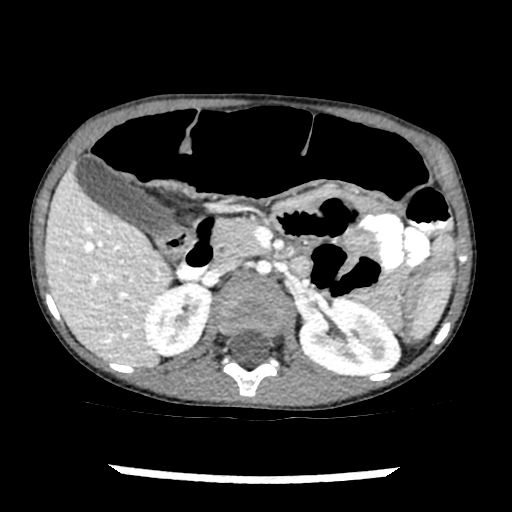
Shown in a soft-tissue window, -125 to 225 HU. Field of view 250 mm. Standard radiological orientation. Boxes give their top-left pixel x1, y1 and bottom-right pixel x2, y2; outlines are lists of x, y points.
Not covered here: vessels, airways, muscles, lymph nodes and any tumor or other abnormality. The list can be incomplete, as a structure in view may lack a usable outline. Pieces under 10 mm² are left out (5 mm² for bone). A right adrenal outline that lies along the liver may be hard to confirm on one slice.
CT, axial slice, 6-year-old boy, IV contrast given.
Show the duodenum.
Outline [206, 214, 212, 214, 215, 216, 215, 224, 212, 233, 215, 257, 211, 265, 198, 280, 184, 281, 177, 276, 178, 266, 192, 242, 196, 221, 201, 216]; x1=289 y1=255 x2=309 y2=276.
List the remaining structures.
Spinal canal: outline [248, 329, 259, 332, 264, 336, 267, 341, 267, 353, 264, 358, 256, 363, 244, 363, 238, 360, 232, 351, 232, 341, 234, 337, 238, 333]
Liver: outline [71, 164, 71, 177, 80, 193, 103, 212, 142, 233, 173, 272, 172, 282, 151, 302, 142, 322, 144, 341, 159, 357, 155, 365, 120, 363, 95, 353, 74, 335, 56, 306, 46, 270, 46, 236, 54, 194]
Gallbladder: outline [84, 155, 98, 159, 165, 207, 175, 219, 175, 231, 169, 236, 157, 237, 119, 219, 91, 201, 77, 186, 72, 173, 75, 162]
Spleen: outline [436, 269, 446, 270, 450, 275, 451, 288, 449, 296, 432, 329, 424, 337, 414, 339, 411, 337, 410, 332, 416, 298, 424, 278, 427, 274]
Pancreas: outline [220, 218, 246, 218, 251, 220, 254, 224, 254, 236, 265, 249, 265, 252, 239, 258, 220, 258, 217, 254, 217, 248, 214, 241, 217, 222]
Small intestine: outline [323, 186, 374, 196, 397, 207, 426, 186, 437, 188, 445, 195, 453, 217, 454, 250, 431, 254, 410, 273, 397, 331, 367, 305, 347, 297, 330, 299, 314, 287, 309, 280, 311, 261, 303, 251, 302, 241, 288, 237, 270, 222, 273, 204]
Large intestine: outline [260, 103, 329, 112, 398, 132, 424, 158, 433, 182, 413, 190, 400, 205, 375, 193, 332, 181, 317, 183, 268, 201, 195, 197, 173, 187, 137, 183, 88, 150, 104, 131, 133, 116, 186, 107, 227, 110]; outline [189, 214, 191, 214, 193, 217, 189, 243, 181, 256, 174, 261, 168, 261, 162, 255, 153, 241, 155, 239, 164, 240, 171, 237, 177, 231, 183, 222, 184, 218]; outline [437, 254, 450, 256, 454, 259, 455, 280, 452, 273, 444, 267, 433, 267, 423, 275, 417, 286, 408, 327, 408, 336, 411, 340, 415, 342, 406, 343, 402, 339, 402, 320, 408, 282, 413, 272, 419, 266, 430, 257]
Right kidney: outline [191, 283, 202, 286, 211, 293, 209, 311, 201, 333, 187, 349, 173, 355, 162, 355, 148, 345, 144, 330, 146, 315, 159, 296, 173, 288]
Left kidney: outline [339, 299, 361, 304, 386, 324, 400, 349, 399, 358, 393, 366, 368, 375, 345, 375, 320, 365, 304, 351, 298, 335, 304, 324, 303, 314, 309, 308, 324, 317, 328, 324, 327, 333, 334, 340, 349, 343, 358, 337, 357, 332, 346, 326, 332, 310, 332, 303]
Skeleton: x1=46 y1=295 x2=59 y2=319; x1=110 y1=363 x2=132 y2=372; outline [225, 359, 229, 363, 237, 364, 247, 372, 251, 372, 259, 366, 266, 363, 268, 364, 271, 360, 274, 360, 277, 363, 277, 365, 274, 367, 276, 369, 276, 374, 265, 376, 262, 378, 257, 385, 253, 395, 242, 395, 240, 393, 240, 389, 237, 382, 223, 370, 225, 365, 222, 362]; x1=370 y1=373 x2=389 y2=380; x1=435 y1=323 x2=449 y2=343
Outer skin contour: outline [213, 94, 321, 100, 364, 106, 427, 130, 449, 149, 461, 175, 471, 211, 475, 275, 469, 303, 457, 331, 439, 356, 421, 372, 381, 395, 336, 409, 268, 411, 190, 407, 152, 399, 103, 379, 82, 365, 57, 338, 36, 298, 28, 246, 32, 202, 54, 155, 81, 124, 109, 108, 157, 95]